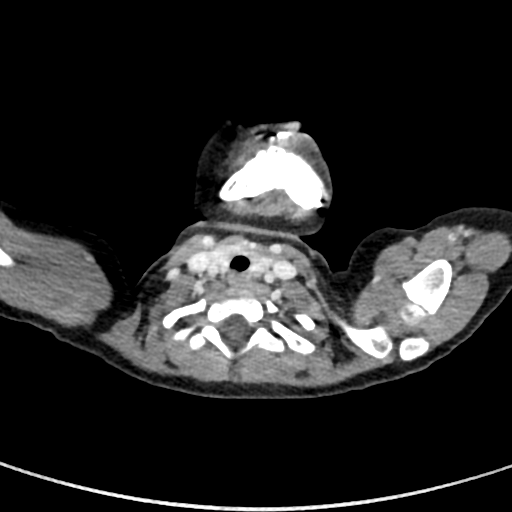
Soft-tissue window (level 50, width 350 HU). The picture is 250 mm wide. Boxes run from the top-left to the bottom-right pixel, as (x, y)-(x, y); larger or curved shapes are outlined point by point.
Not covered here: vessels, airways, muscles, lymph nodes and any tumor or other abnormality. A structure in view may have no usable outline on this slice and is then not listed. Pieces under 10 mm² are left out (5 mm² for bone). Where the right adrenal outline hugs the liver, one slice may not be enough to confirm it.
CT, axial slice, female aged 5, with contrast.
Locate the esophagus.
At (228, 275)-(253, 287).
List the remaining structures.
Vertebral canal: outline (232, 315) (241, 316) (244, 318) (249, 326) (249, 334) (247, 339) (239, 345) (234, 345) (227, 341) (221, 332) (222, 323) (226, 318)
Bone: (0, 251)-(10, 264); outline (201, 300) (205, 303) (205, 306) (200, 311) (183, 315) (169, 326) (166, 326) (164, 324) (164, 319) (166, 316) (174, 310) (194, 304); (176, 330)-(188, 339); outline (209, 325) (213, 326) (217, 331) (221, 341) (228, 351) (227, 354) (208, 339) (206, 339) (201, 345) (196, 348) (193, 348) (190, 345) (191, 338) (200, 333) (206, 326); outline (240, 299) (257, 301) (262, 309) (261, 316) (255, 321) (250, 321) (239, 313) (232, 313) (215, 322) (212, 322) (209, 319) (208, 311) (214, 304) (220, 304) (229, 300); outline (271, 146) (278, 146) (298, 156) (317, 176) (322, 187) (320, 204) (317, 207) (303, 208) (281, 188) (239, 199) (230, 200) (221, 196) (220, 193) (227, 181) (260, 151); outline (260, 328) (263, 328) (276, 339) (279, 340) (283, 344) (282, 349) (279, 351) (274, 351) (265, 349) (256, 344) (249, 346) (248, 344) (251, 337); outline (275, 322) (308, 341) (313, 347) (312, 350) (308, 353) (302, 353) (290, 347) (273, 328) (273, 324); (297, 314)-(313, 329); outline (348, 328) (358, 330) (380, 328) (384, 332) (390, 344) (390, 348) (381, 357) (372, 355) (361, 348) (352, 340) (347, 332); outline (414, 338) (420, 338) (424, 340) (427, 344) (427, 347) (422, 353) (412, 358) (405, 359) (400, 353) (400, 347) (404, 341); outline (437, 260) (444, 260) (451, 268) (451, 278) (447, 292) (434, 312) (425, 312) (421, 315) (416, 315) (410, 309) (412, 301) (403, 286) (406, 282)
Body surface (skin): outline (226, 122) (292, 124) (314, 139) (327, 162) (333, 186) (329, 212) (315, 243) (320, 252) (336, 264) (343, 262) (367, 235) (382, 228) (418, 226) (465, 207) (510, 208) (510, 297) (466, 340) (425, 369) (365, 389) (308, 399) (221, 399) (164, 389) (130, 377) (31, 325) (1, 318) (1, 201) (42, 220) (93, 232) (112, 247) (128, 272) (138, 274) (168, 248) (187, 224) (192, 210) (193, 177) (198, 155) (211, 133)